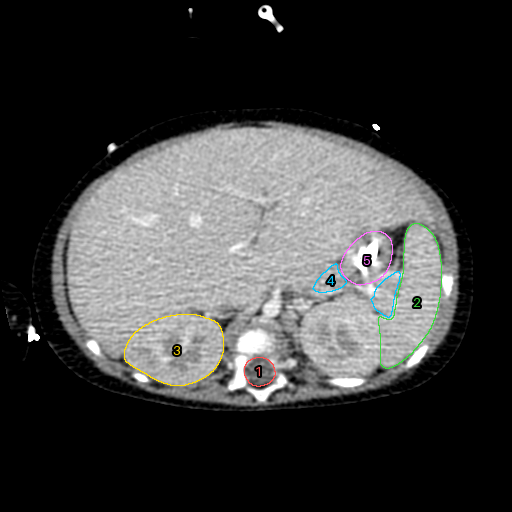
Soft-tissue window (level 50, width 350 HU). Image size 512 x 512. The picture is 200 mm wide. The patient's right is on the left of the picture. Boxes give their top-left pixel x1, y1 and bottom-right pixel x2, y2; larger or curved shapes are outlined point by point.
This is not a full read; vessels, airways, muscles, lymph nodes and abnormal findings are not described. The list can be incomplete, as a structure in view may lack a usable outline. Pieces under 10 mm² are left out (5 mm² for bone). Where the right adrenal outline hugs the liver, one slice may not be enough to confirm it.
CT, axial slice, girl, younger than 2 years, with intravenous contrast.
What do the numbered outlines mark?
1: spinal canal
2: spleen
3: right kidney
4: pancreas
5: stomach
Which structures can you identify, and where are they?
Liver: outline [235, 127, 273, 127, 311, 134, 346, 144, 381, 160, 414, 183, 438, 230, 421, 221, 410, 221, 395, 229, 363, 231, 308, 287, 275, 287, 238, 309, 198, 309, 156, 316, 137, 326, 126, 338, 121, 355, 111, 358, 80, 324, 68, 298, 66, 251, 76, 214, 104, 181, 126, 166, 190, 138]; 76.0 cm²
Right kidney: outline [176, 314, 196, 314, 214, 320, 220, 326, 223, 336, 223, 352, 213, 371, 185, 385, 158, 381, 124, 359, 124, 349, 135, 331, 153, 320]; 8.5 cm²
Right adrenal gland: x1=204 y1=311 x2=239 y2=319
Spinal canal: outline [255, 357, 266, 358, 273, 364, 275, 375, 273, 379, 267, 384, 260, 386, 252, 385, 248, 382, 244, 375, 244, 366, 246, 362]
Left adrenal gland: x1=294 y1=297 x2=324 y2=315
Left kidney: outline [356, 293, 364, 296, 373, 310, 378, 339, 377, 364, 371, 372, 361, 375, 334, 376, 323, 373, 313, 365, 304, 351, 300, 339, 302, 322, 314, 307]; 8.1 cm²
Pancreas: x1=312 y1=263 x2=346 y2=292; outline [396, 271, 399, 271, 400, 273, 399, 282, 394, 295, 391, 315, 387, 317, 374, 308, 370, 299, 374, 295, 376, 287, 385, 278]; 2.2 cm²
Stomach: outline [370, 231, 381, 231, 390, 238, 392, 244, 391, 260, 383, 276, 370, 283, 359, 285, 351, 282, 343, 275, 340, 263, 349, 246, 361, 235]; 3.3 cm²
Spleen: outline [413, 223, 426, 227, 437, 242, 441, 261, 440, 297, 431, 328, 422, 341, 401, 362, 385, 368, 380, 364, 378, 317, 390, 319, 394, 314, 403, 272, 405, 233]; 8.5 cm²
Bones: x1=87 y1=340 x2=99 y2=354; x1=135 y1=373 x2=147 y2=381; x1=229 y1=355 x2=246 y2=389; x1=238 y1=330 x2=269 y2=353; outline [280, 375, 285, 379, 285, 382, 281, 386, 271, 390, 263, 400, 258, 399, 249, 389, 262, 391, 276, 384, 277, 379]; x1=332 y1=378 x2=362 y2=386; x1=407 y1=345 x2=427 y2=366; x1=442 y1=275 x2=452 y2=294
Skin surface: outline [257, 107, 312, 110, 365, 126, 402, 151, 451, 199, 471, 244, 473, 298, 464, 336, 440, 371, 407, 391, 357, 403, 270, 411, 209, 411, 168, 406, 107, 391, 76, 375, 46, 347, 19, 337, 4, 309, 1, 295, 26, 278, 50, 216, 73, 185, 109, 148, 145, 128, 184, 114]